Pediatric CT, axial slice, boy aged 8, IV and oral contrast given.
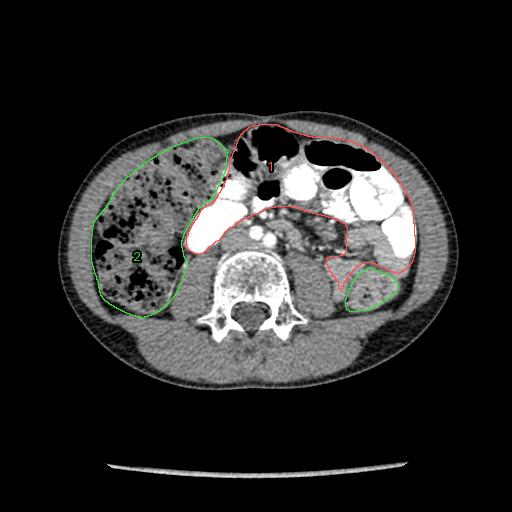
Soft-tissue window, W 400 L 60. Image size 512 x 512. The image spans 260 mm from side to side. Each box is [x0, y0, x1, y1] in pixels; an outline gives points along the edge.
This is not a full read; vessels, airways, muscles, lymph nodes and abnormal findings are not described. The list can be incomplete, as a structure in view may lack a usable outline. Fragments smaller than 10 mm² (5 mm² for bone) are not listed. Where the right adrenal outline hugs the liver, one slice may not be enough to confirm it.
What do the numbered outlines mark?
1: small intestine
2: large intestine
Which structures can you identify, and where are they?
Large intestine: outline 197,137 211,137 228,150 225,172 213,197 198,209 183,235 181,246 186,269 175,295 151,315 131,315 109,304 100,295 91,262 93,222 117,187 135,169 164,150; outline 369,267 391,276 397,282 397,290 385,301 371,308 358,311 349,311 346,309 345,299 350,285 362,271
Small intestine: outline 258,124 277,124 308,136 352,141 378,156 398,178 411,202 415,252 410,265 396,273 371,262 362,263 339,289 326,258 346,251 345,224 295,206 267,208 230,227 203,253 188,250 185,247 188,231 200,210 212,203 220,191 240,134 249,126
Bones: outline 242,253 275,257 280,263 287,279 293,308 306,321 295,323 285,339 279,337 272,328 261,329 271,315 271,309 264,301 237,301 231,307 230,317 241,328 230,329 218,341 212,335 211,326 199,321 213,306 214,284 219,266
Skin surface: outline 296,111 330,112 363,122 401,143 429,171 447,202 457,235 455,278 437,316 411,344 386,361 350,377 308,387 187,388 150,377 118,359 81,323 66,297 59,274 58,245 64,217 90,169 123,138 168,120 217,112 267,117